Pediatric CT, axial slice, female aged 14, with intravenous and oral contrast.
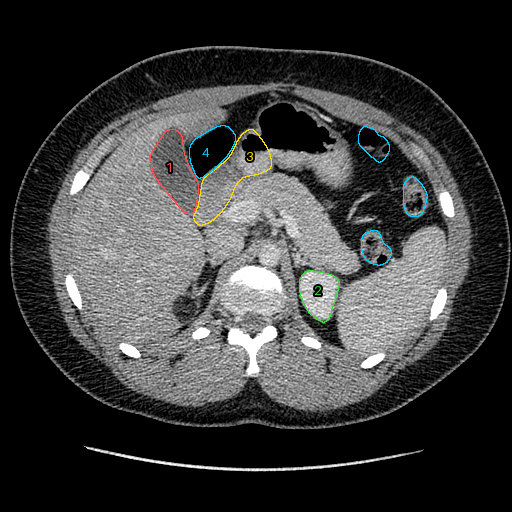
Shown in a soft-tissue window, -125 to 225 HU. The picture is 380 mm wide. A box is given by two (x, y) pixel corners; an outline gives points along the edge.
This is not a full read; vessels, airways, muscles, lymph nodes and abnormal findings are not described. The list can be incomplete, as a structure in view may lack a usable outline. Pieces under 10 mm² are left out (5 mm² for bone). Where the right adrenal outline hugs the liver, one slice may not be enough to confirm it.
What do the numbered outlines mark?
1: gallbladder
2: left kidney
3: duodenum
4: large intestine
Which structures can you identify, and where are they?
| Structure | Location |
|---|---|
| Liver | outline (209, 107) (220, 108) (226, 113) (220, 122) (194, 138) (168, 127) (159, 135) (148, 157) (153, 177) (191, 220) (205, 244) (205, 253) (172, 304) (171, 312) (179, 322) (177, 329) (151, 345) (132, 345) (102, 323) (84, 289) (73, 248) (74, 209) (93, 175) (129, 133) (159, 118); about 110.0 cm² on this slice |
| Gallbladder | outline (169, 129) (175, 129) (181, 134) (185, 157) (198, 183) (197, 200) (192, 213) (184, 212) (176, 204) (152, 172) (150, 154) (163, 133); about 14.0 cm² on this slice |
| Large intestine | outline (220, 125) (228, 126) (233, 131) (235, 134) (234, 144) (227, 156) (213, 170) (203, 177) (198, 178) (195, 175) (190, 163) (190, 144) (201, 134); outline (363, 126) (375, 129) (379, 135) (383, 136) (387, 140) (389, 144) (389, 151) (382, 161) (376, 161) (359, 145) (358, 134); outline (370, 230) (377, 230) (383, 242) (391, 250) (391, 255) (389, 259) (387, 262) (383, 264) (373, 264) (366, 260) (363, 256) (361, 250) (361, 238) (365, 232); outline (411, 176) (415, 177) (422, 184) (427, 194) (423, 211) (418, 216) (408, 215) (403, 205) (403, 184); about 22.2 cm² on this slice |
| Right adrenal gland | outline (195, 279) (197, 279) (198, 288) (200, 288) (210, 279) (206, 288) (196, 298) (192, 297) (189, 292) (190, 285) (192, 281); about 1.3 cm² on this slice |
| Duodenum | outline (248, 129) (253, 129) (266, 145) (271, 158) (270, 168) (261, 173) (243, 177) (236, 184) (222, 211) (210, 222) (202, 225) (197, 224) (193, 215) (198, 205) (203, 178) (229, 156) (240, 135); about 17.9 cm² on this slice |
| Pancreas | outline (269, 173) (290, 176) (317, 199) (327, 212) (338, 236) (357, 255) (359, 265) (354, 272) (343, 275) (309, 264) (274, 210) (258, 201) (232, 198) (232, 192) (240, 181); about 30.1 cm² on this slice |
| Spinal canal | outline (250, 312) (259, 314) (263, 319) (263, 324) (260, 329) (253, 333) (247, 332) (239, 322) (240, 318) (243, 315) |
| Stomach | outline (277, 100) (288, 100) (313, 113) (345, 141) (351, 160) (351, 175) (344, 186) (334, 187) (321, 181) (311, 168) (281, 169) (277, 166) (255, 125) (262, 108); about 28.9 cm² on this slice |
| Left kidney | outline (308, 270) (331, 274) (339, 281) (331, 314) (324, 322) (318, 320) (308, 312) (300, 296) (299, 279) (301, 275); about 8.7 cm² on this slice |
| Spleen | outline (427, 226) (443, 231) (446, 249) (439, 286) (425, 315) (404, 337) (375, 352) (348, 348) (337, 328) (340, 293) (360, 278) (398, 262) (409, 236); about 45.5 cm² on this slice |
| Skeleton | outline (69, 275) (72, 277) (76, 284) (81, 299) (81, 307) (78, 307) (74, 303) (68, 293) (65, 280) (66, 277); outline (81, 170) (88, 175) (88, 178) (80, 189) (72, 193) (72, 183) (76, 174); outline (122, 343) (126, 343) (133, 346) (139, 352) (139, 356) (133, 357) (124, 353) (120, 348) (120, 345); (192, 327)-(209, 339); outline (269, 325) (275, 328) (276, 335) (275, 337) (269, 341) (266, 341) (260, 346) (255, 356) (258, 371) (248, 374) (247, 369) (250, 364) (249, 353) (243, 346) (229, 343) (229, 332) (232, 328) (236, 328) (241, 330) (243, 333) (247, 334) (253, 339) (259, 335) (266, 326); outline (246, 266) (265, 268) (270, 271) (277, 276) (280, 281) (281, 289) (277, 290) (273, 287) (271, 289) (263, 290) (252, 287) (245, 283) (240, 283) (240, 279) (237, 281) (232, 281) (231, 277) (234, 273) (240, 268); (301, 336)-(320, 348); outline (378, 353) (382, 353) (384, 355) (380, 361) (371, 367) (362, 367) (361, 364) (364, 360); outline (441, 289) (445, 290) (446, 292) (446, 302) (437, 316) (433, 319) (430, 319) (433, 301) (438, 291); outline (442, 192) (448, 193) (451, 198) (454, 213) (452, 216) (445, 214) (442, 209) (439, 197) |
| Outer skin contour | outline (198, 46) (324, 50) (389, 64) (432, 89) (460, 118) (479, 146) (510, 223) (509, 284) (495, 323) (479, 347) (446, 377) (395, 411) (357, 425) (313, 431) (280, 429) (257, 423) (227, 427) (174, 425) (112, 407) (92, 397) (62, 373) (29, 330) (12, 284) (10, 233) (18, 191) (34, 155) (65, 114) (107, 79) (157, 54) |